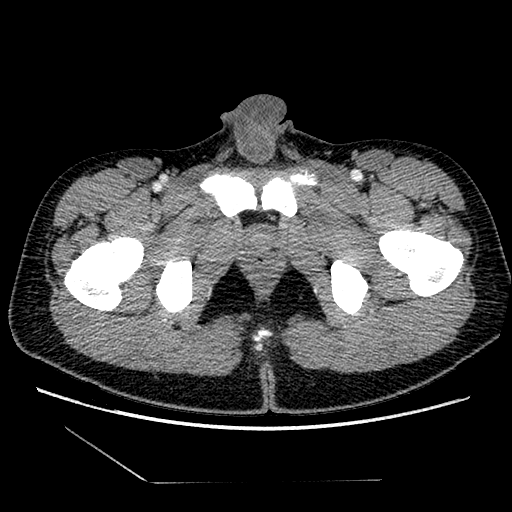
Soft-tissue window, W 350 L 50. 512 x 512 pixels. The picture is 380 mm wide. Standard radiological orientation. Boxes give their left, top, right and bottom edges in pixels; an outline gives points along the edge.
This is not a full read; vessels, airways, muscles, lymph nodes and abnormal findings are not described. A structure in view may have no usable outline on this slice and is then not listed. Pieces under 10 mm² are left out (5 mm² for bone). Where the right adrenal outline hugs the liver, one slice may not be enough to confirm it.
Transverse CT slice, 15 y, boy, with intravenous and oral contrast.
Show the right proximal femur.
Outline (120, 238) (133, 238) (142, 245) (142, 258) (138, 267) (117, 286) (121, 295) (120, 301) (109, 310) (97, 309) (82, 303) (71, 293) (64, 282) (72, 262) (90, 247).
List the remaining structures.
- Rectum: left=248, top=254, right=279, bottom=289
- Prostate: left=242, top=225, right=275, bottom=253
- Left proximal femur: outline (394, 231) (425, 234) (443, 242) (449, 242) (460, 251) (463, 258) (453, 280) (443, 289) (430, 295) (419, 295) (413, 291) (410, 287) (409, 276) (391, 263) (383, 255) (379, 246) (380, 238)
- Other bones: left=156, top=260, right=192, bottom=311; left=201, top=174, right=257, bottom=216; left=256, top=331, right=267, bottom=338; left=261, top=178, right=296, bottom=216; left=292, top=174, right=313, bottom=184; left=330, top=260, right=367, bottom=314
- Outer skin contour: outline (260, 94) (279, 98) (290, 121) (298, 129) (327, 142) (343, 144) (373, 139) (414, 142) (442, 152) (468, 174) (491, 213) (510, 267) (510, 293) (493, 342) (449, 373) (410, 393) (368, 407) (307, 417) (273, 414) (250, 418) (209, 417) (167, 411) (112, 395) (27, 355) (12, 333) (8, 311) (10, 297) (30, 224) (56, 179) (75, 164) (100, 154) (136, 148) (173, 150) (194, 144) (215, 132) (226, 113) (245, 99)